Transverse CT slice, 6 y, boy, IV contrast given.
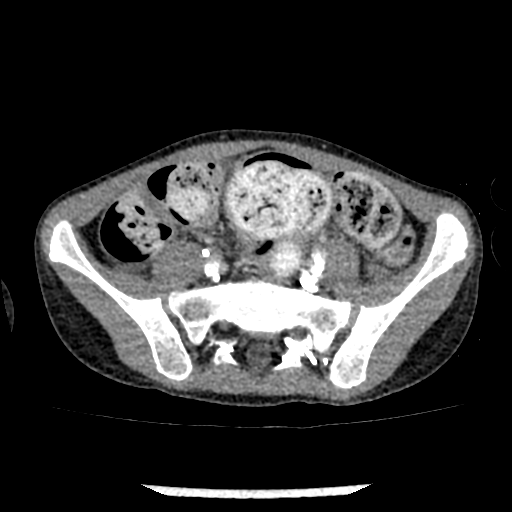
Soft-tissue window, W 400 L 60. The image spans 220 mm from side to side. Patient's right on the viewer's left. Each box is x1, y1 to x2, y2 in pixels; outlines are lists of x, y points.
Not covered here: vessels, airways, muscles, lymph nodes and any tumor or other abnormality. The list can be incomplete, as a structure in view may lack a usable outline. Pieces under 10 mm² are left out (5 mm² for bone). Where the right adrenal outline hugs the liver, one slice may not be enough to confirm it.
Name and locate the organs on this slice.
- Large intestine: outline [264, 150, 277, 150, 309, 160, 324, 173, 348, 169, 378, 180, 399, 202, 401, 223, 412, 226, 415, 231, 409, 260, 392, 267, 389, 275, 372, 280, 366, 264, 375, 262, 375, 256, 351, 238, 333, 218, 329, 218, 313, 236, 285, 237, 265, 257, 255, 258, 242, 247, 221, 206, 214, 223, 204, 227, 179, 228, 141, 264, 124, 266, 103, 252, 97, 235, 102, 213, 118, 194, 149, 171, 171, 162, 232, 161]; about 43.4 cm² on this slice
- Rectum: outline [288, 238, 298, 239, 302, 243, 303, 255, 298, 266, 287, 276, 280, 278, 271, 272, 269, 267, 269, 261, 274, 249, 281, 242]; about 1.9 cm² on this slice
- Skeleton: outline [63, 220, 70, 225, 85, 258, 110, 285, 135, 299, 160, 298, 162, 309, 177, 331, 189, 357, 191, 370, 185, 378, 172, 379, 158, 371, 151, 347, 141, 328, 106, 291, 80, 271, 50, 259, 51, 236, 54, 227]; outline [249, 281, 302, 290, 334, 301, 347, 301, 351, 305, 347, 323, 335, 332, 323, 351, 315, 347, 313, 333, 305, 325, 274, 332, 252, 331, 225, 319, 212, 322, 201, 341, 195, 343, 169, 307, 168, 298, 172, 292]; x1=215 y1=348 x2=233 y2=365; x1=274 y1=355 x2=301 y2=371; outline [443, 213, 453, 215, 463, 226, 467, 238, 465, 256, 429, 281, 404, 305, 374, 344, 363, 381, 348, 388, 335, 385, 330, 379, 330, 366, 351, 333, 360, 307, 388, 303, 414, 279, 430, 254, 436, 236, 436, 221]
- Outer skin contour: outline [234, 129, 288, 132, 320, 138, 408, 178, 444, 190, 467, 205, 483, 240, 477, 300, 465, 336, 438, 369, 400, 391, 355, 405, 306, 402, 237, 407, 121, 383, 85, 365, 62, 342, 46, 310, 36, 271, 34, 243, 45, 210, 65, 192, 175, 142, 206, 132]